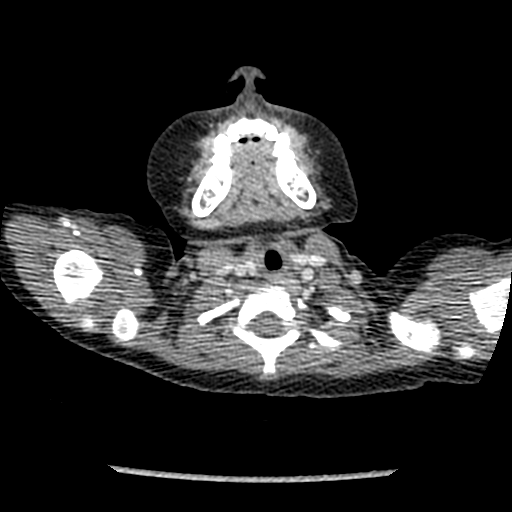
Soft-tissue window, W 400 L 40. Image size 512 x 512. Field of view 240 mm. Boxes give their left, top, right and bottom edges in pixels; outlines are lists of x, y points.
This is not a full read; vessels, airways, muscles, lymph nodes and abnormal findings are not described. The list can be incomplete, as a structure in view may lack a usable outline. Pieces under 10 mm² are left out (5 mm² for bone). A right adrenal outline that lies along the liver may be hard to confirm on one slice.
Axial CT image, 3 y, female, with intravenous and oral contrast.
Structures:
- Spinal canal: outline (263, 312) (273, 313) (281, 319) (283, 323) (283, 328) (278, 335) (274, 337) (265, 337) (257, 335) (253, 332) (251, 320) (255, 316)
- Esophagus: left=262, top=272, right=297, bottom=286
- Bones: outline (71, 250) (79, 250) (89, 256) (95, 261) (97, 268) (102, 273) (101, 279) (94, 286) (89, 295) (77, 297) (73, 302) (68, 303) (57, 288) (54, 281) (53, 270) (59, 255); outline (122, 309) (129, 310) (132, 313) (136, 322) (136, 329) (134, 331) (134, 334) (129, 339) (120, 339) (113, 332) (113, 321) (118, 311); outline (242, 118) (261, 119) (275, 126) (278, 133) (287, 133) (290, 147) (297, 158) (296, 165) (303, 169) (315, 193) (315, 202) (310, 208) (301, 208) (279, 186) (275, 173) (278, 157) (272, 153) (275, 141) (250, 133) (241, 134) (236, 142) (230, 143) (232, 151) (228, 166) (232, 171) (232, 177) (225, 197) (206, 216) (200, 217) (193, 212) (193, 197) (205, 172) (212, 165) (209, 161) (214, 154) (212, 140) (218, 134) (225, 133) (231, 124); outline (235, 297) (237, 297) (239, 300) (238, 305) (213, 317) (204, 324) (200, 324) (197, 319) (204, 312) (207, 312) (222, 304) (234, 300); outline (235, 326) (247, 332) (253, 332) (259, 338) (264, 339) (280, 338) (291, 329) (294, 329) (299, 335) (293, 343) (286, 346) (279, 352) (279, 355) (275, 358) (274, 361) (274, 371) (265, 372) (263, 370) (265, 362) (262, 355) (256, 349) (239, 338) (234, 333) (233, 331) (235, 329); outline (275, 286) (282, 286) (284, 288) (283, 290) (288, 294) (289, 303) (295, 312) (293, 316) (293, 321) (295, 323) (294, 325) (285, 325) (282, 322) (283, 318) (270, 310) (263, 310) (256, 314) (247, 323) (241, 324) (238, 316) (245, 300) (251, 294) (261, 293) (266, 288); left=313, top=331, right=338, bottom=348; left=329, top=307, right=350, bottom=321; outline (395, 312) (415, 322) (430, 322) (433, 324) (439, 333) (437, 336) (438, 342) (435, 346) (429, 350) (416, 349) (403, 344) (400, 340) (397, 339) (396, 335) (393, 332) (391, 321) (391, 316); left=459, top=344, right=472, bottom=356; outline (503, 278) (508, 278) (509, 283) (508, 291) (503, 296) (506, 301) (504, 305) (504, 313) (502, 315) (502, 321) (500, 323) (500, 327) (495, 330) (496, 332) (489, 333) (485, 325) (481, 323) (480, 320) (476, 317) (477, 314) (475, 308) (471, 304) (469, 296) (472, 293) (476, 293) (480, 289) (487, 288) (499, 282)
- Skin surface: outline (247, 76) (267, 98) (313, 116) (339, 141) (356, 193) (355, 210) (340, 228) (339, 236) (368, 265) (385, 268) (418, 244) (445, 234) (462, 233) (510, 240) (510, 305) (489, 359) (476, 378) (466, 383) (434, 383) (397, 392) (342, 398) (202, 391) (166, 381) (69, 341) (22, 305) (1, 284) (1, 214) (4, 211) (17, 204) (31, 203) (119, 213) (146, 221) (154, 219) (157, 209) (148, 187) (147, 163) (155, 142) (180, 117) (225, 101)